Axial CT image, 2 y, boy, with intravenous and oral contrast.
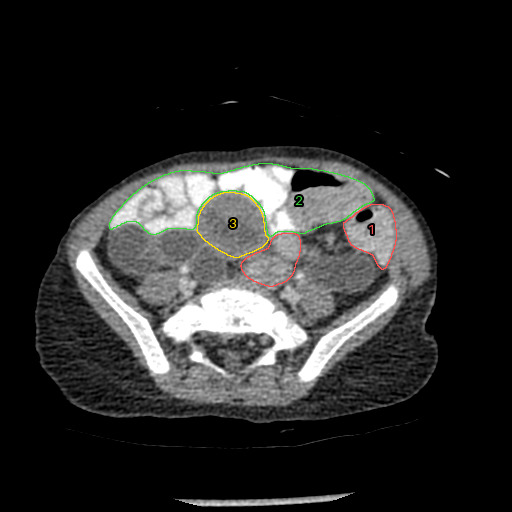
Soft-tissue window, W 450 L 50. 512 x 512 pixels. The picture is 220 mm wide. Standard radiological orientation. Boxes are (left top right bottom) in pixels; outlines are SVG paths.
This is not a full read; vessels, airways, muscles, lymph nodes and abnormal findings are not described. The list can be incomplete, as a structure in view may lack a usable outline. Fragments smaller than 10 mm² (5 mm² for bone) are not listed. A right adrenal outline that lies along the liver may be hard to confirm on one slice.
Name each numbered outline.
1: large bowel
2: small bowel
3: bladder
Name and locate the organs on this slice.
- Small bowel: outline M258 163L312 168L348 176L364 183L374 200L340 221L305 233L278 231L269 236L260 205L247 193L235 190L210 196L199 208L193 229L168 228L150 234L135 221L109 228L112 216L133 193L164 174L179 170L222 173Z
- Bladder: outline M223 192L245 194L259 207L263 216L265 234L268 237L262 247L239 257H233L209 244L197 232L200 210L210 198Z
- Large bowel: (240 233 300 286); (343 204 396 269)
- Bone: outline M83 250L88 252L97 270L111 290L125 304L146 319L168 363L169 368L167 371L164 373H155L150 368L130 327L76 267L77 258Z; outline M223 288L258 293L272 303L275 312H283L291 324L297 325L306 338L291 348L276 350L273 363L258 365L255 364L276 343L272 336L263 331L232 333L202 329L195 330L183 340H177L164 331V324L183 307L190 303L201 307L200 300L203 296Z; outline M194 351L200 352L203 359L207 360L210 364L224 372L223 373L218 371L214 367L203 362L193 360L190 357Z; outline M390 286H393L397 290L395 302L347 338L335 350L314 378L308 381L301 380L298 374L322 337L350 321L368 308Z
- Body surface (skin): outline M258 146L314 147L344 154L385 176L418 207L431 230L437 251V284L430 315L436 362L427 381L413 395L393 405L336 418L291 423L219 417L120 418L93 413L72 403L44 370L36 350L34 333L40 284L69 225L102 193L150 164L185 152Z